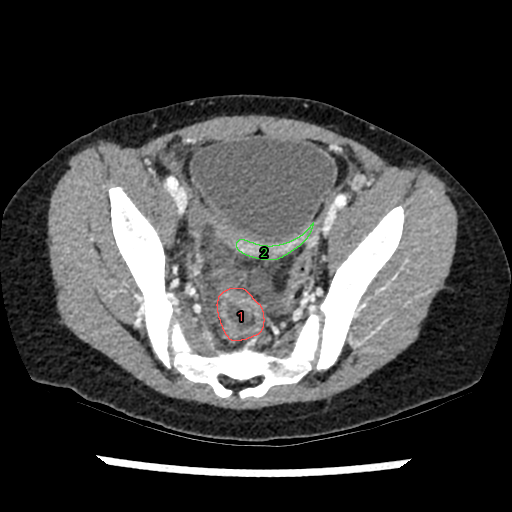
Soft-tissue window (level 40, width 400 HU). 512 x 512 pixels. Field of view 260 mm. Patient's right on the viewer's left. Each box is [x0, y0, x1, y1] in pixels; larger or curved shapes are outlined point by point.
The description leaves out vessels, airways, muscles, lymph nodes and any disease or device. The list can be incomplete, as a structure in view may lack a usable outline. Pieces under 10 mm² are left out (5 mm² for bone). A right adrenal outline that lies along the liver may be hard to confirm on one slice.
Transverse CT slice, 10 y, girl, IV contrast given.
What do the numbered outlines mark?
1: rectum
2: uterus with cervix
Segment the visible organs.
- Bladder: outline 252,135 308,142 324,151 335,166 333,182 312,220 298,235 279,243 258,243 232,231 200,194 191,176 190,164 197,151 217,142
- Small bowel: [210, 264, 235, 280]
- Rectum: [216, 288, 264, 340]
- Uterus with cervix: outline 313,222 311,231 307,238 299,246 277,259 261,259 252,257 242,253 236,247 236,242 239,239 244,239 256,244 268,246 282,244 301,235
- Large bowel: outline 308,250 311,250 313,253 311,271 293,298 289,300 284,296 286,283 296,260 301,254
- Bone: outline 112,187 122,189 155,230 162,245 163,296 172,311 168,325 169,367 154,350 145,321 143,294 113,235 109,196; outline 311,314 318,317 319,324 317,346 313,359 309,361 311,368 296,382 273,385 259,397 242,398 240,392 260,385 265,379 263,374 238,379 219,373 215,377 217,381 231,391 227,397 220,397 208,383 189,380 174,365 176,352 171,336 175,324 179,325 191,354 212,358 247,349 267,357 286,359 291,356 300,332; outline 398,206 404,214 398,245 359,299 336,359 328,367 318,369 316,366 325,323 325,315 320,306 333,277 381,220
- Body surface (skin): outline 230,94 299,97 344,110 424,151 471,195 493,226 510,258 511,270 510,300 489,358 474,383 449,397 346,431 299,439 244,442 175,432 42,383 31,374 1,300 1,213 13,195 60,149 108,122 186,100